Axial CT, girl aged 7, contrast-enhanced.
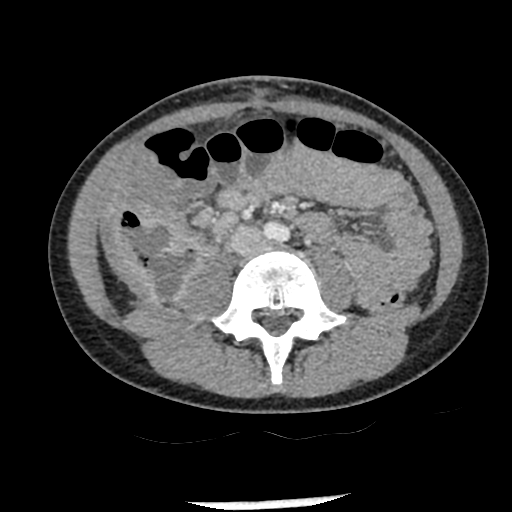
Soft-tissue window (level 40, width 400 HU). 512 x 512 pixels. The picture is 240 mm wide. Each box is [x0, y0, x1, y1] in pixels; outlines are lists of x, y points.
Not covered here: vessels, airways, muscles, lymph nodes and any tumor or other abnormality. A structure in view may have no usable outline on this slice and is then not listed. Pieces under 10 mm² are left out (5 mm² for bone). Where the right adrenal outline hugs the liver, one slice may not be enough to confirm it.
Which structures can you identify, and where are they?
Large intestine at outline 178,125 188,126 196,132 215,169 216,189 208,196 191,199 185,208 185,218 191,229 217,252 197,265 172,303 159,304 136,296 114,276 104,255 98,222 106,189 123,157 143,137; outline 296,115 318,116 344,126 366,130 382,141 385,148 384,156 377,163 364,163 336,157 327,150 319,151 310,148 284,129 284,120 288,116; [368, 291, 405, 315]. Small intestine at outline 256,116 277,117 283,131 310,150 328,152 347,162 395,168 406,176 427,212 425,217 434,226 428,237 434,261 412,290 389,289 366,308 356,306 351,300 352,280 342,255 304,235 296,224 296,216 300,212 320,210 326,212 342,232 372,237 377,233 382,209 379,206 355,209 294,194 240,210 214,203 220,177 203,142 211,134 233,130 242,120. Skeleton: outline 276,251 293,254 304,262 313,274 324,305 338,316 345,317 342,323 322,330 315,339 295,335 278,384 271,380 270,365 258,337 250,336 238,341 213,321 229,307 234,283 246,264 259,255 with a hole 265,306 272,309 298,307 304,315 276,337 251,320 251,311. Outer skin contour at outline 256,75 322,82 384,109 422,136 449,162 479,211 487,242 488,276 483,303 471,329 435,367 406,385 370,401 305,413 235,413 167,399 130,385 99,366 76,341 58,306 48,262 50,225 66,184 84,158 122,123 173,93 213,80.